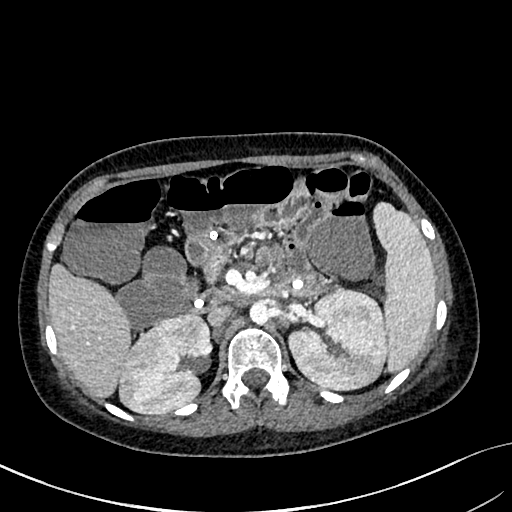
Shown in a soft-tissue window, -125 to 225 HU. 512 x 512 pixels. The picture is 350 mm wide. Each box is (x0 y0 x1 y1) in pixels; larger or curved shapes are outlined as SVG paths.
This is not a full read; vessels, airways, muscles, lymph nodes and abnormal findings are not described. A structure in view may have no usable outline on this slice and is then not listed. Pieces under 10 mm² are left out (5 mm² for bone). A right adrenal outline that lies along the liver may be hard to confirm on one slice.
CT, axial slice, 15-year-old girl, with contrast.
On this slice:
| Structure | Location |
|---|---|
| Vertebral canal | (241 368 270 389) |
| Liver | outline M55 264H61L71 274L105 290L127 319L130 346L115 388L106 398H98L87 391L63 359L49 306V278Z |
| Spleen | outline M380 201L391 204L415 223L428 246L436 279L435 308L427 336L410 363L390 373L387 371L388 340L384 317L387 252L373 221L374 207Z |
| Duodenum | outline M211 287H215L223 291L228 294L231 297V299L224 303L216 304L212 310L207 312H189L187 309L193 297Z; outline M291 275L295 276L302 281V286L297 296H293L286 289L278 290L275 289L273 286L282 279Z |
| Small bowel | outline M327 167H338L349 173L364 170L373 177L365 201L354 198L338 201L317 217L305 232L304 251L312 267L329 283L327 292L300 297L304 286L302 279L289 274L274 282L272 277L276 266L272 262L265 267H257L254 263L257 247L287 238L296 227L295 221L279 228L245 231L227 250L226 264L215 283L206 284L201 269L186 257L185 239L198 240L214 226L237 232L246 230L262 209L274 208L291 195L302 173Z |
| Large bowel | outline M148 177L160 181L163 194L143 248L164 245L177 250L187 263L186 270L201 282V290L191 296L185 310L135 332L114 296L120 286L71 272L64 262L62 245L74 214L86 200L115 184Z; outline M264 165H283L296 173L297 184L283 201L260 209L245 229L236 230L214 224L198 238L186 235L182 216L171 209L165 199L172 176L208 177L242 167Z; outline M347 200L359 201L365 207L375 258L373 274L360 282L348 281L340 275L316 268L304 246L311 225L328 210Z |
| Right kidney | outline M180 314L199 316L209 332L202 355L189 357L178 353L173 356L178 374H195L198 377L199 392L185 405L166 413L145 414L126 407L120 401L118 388L130 350L143 334Z |
| Left kidney | outline M337 290L359 292L374 300L381 312L386 339L385 360L377 378L367 385L344 391L329 389L304 375L288 342V335L300 330L337 357L348 355L328 333L326 324L315 309V304L322 297Z |
| Bone | (46 326 56 353); (106 404 132 420); (176 404 196 415); outline M252 328L268 334L279 349L281 373L288 386L285 401L281 404L266 387L270 374L262 367L255 365L245 370L240 376L247 391L240 396L237 407H233L223 393L229 374L228 354L230 344L237 334Z; (321 391 342 402); outline M406 369L409 371L407 376L398 385L387 392L386 389L391 381L400 372Z; (421 220 434 238); (436 301 446 328) |
| Body surface (skin) | outline M263 132H333L366 138L394 154L436 198L461 241L477 296L479 347L475 365L463 388L450 401L420 417L330 447L270 457H181L137 451L92 435L57 416L41 400L30 381L18 331V290L24 258L32 235L51 202L81 170L124 148L184 136Z |